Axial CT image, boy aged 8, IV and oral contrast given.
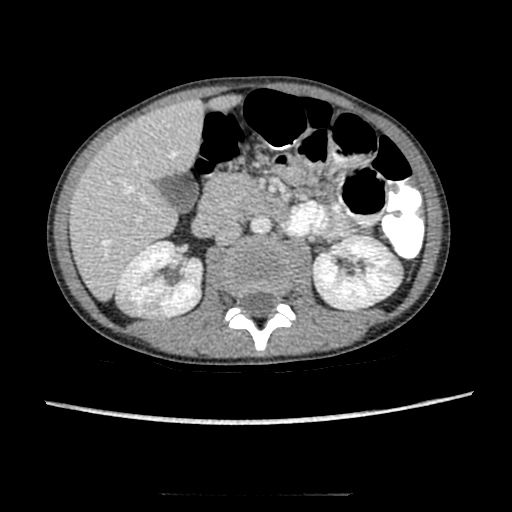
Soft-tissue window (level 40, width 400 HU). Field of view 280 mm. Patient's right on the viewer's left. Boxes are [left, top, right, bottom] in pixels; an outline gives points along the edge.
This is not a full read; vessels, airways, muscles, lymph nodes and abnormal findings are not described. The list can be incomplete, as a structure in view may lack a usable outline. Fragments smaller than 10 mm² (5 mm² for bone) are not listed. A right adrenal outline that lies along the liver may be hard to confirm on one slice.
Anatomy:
- Liver: outline 226,94 240,94 241,99 228,110 204,109 199,145 191,165 185,171 160,175 151,181 176,215 173,229 138,249 119,272 111,296 105,301 96,299 78,272 69,229 72,199 84,172 107,142 142,116 182,102 194,99 208,102; 45.7 cm²
- Right kidney: outline 164,240 172,242 192,260 196,259 202,264 201,293 198,300 190,309 174,316 145,318 126,313 116,300 122,275 140,252; 15.3 cm²
- Gallbladder: outline 182,174 190,175 195,179 198,187 198,195 194,204 188,211 184,213 178,213 157,189 153,181 165,176; 3.7 cm²
- Large intestine: outline 254,88 271,88 328,102 333,105 331,122 326,127 308,127 287,147 253,151 220,161 207,175 195,175 191,169 202,149 206,113 223,114 236,110; outline 378,128 405,156 421,187 424,233 418,252 411,257 400,254 382,229 389,188 385,178 372,168 377,155; 31.6 cm²
- Duodenum: outline 253,204 275,205 283,208 288,213 288,215 285,218 276,218 265,214 250,214 234,221 215,234 204,238 198,237 192,231 192,225 194,221 200,217 226,214 239,208; 4.0 cm²
- Pancreas: outline 225,173 244,175 251,185 248,196 240,204 230,209 213,213 199,213 199,201 206,183 211,178; 4.9 cm²
- Small intestine: outline 341,108 364,118 376,132 377,144 368,166 385,184 386,199 381,218 370,230 332,243 285,236 281,225 291,214 295,193 272,169 270,159 294,146 309,130 329,129; 31.8 cm²
- Left kidney: outline 353,236 370,236 382,243 400,262 403,277 387,297 359,309 344,310 332,306 321,296 314,284 312,269 319,254; 15.3 cm²
- Bones: outline 280,304 288,306 294,314 295,318 290,320 291,323 288,327 282,326 274,329 270,333 266,345 262,350 256,349 254,340 251,334 246,329 231,328 229,326 229,321 225,318 226,314 230,309 238,308 239,313 250,320 254,326 261,331 265,328 269,320 279,312 276,308
- Skin surface: outline 219,77 293,77 319,82 385,112 420,144 445,194 449,212 449,249 435,290 407,322 364,347 325,359 259,366 190,365 151,357 119,345 92,329 72,309 54,277 46,235 51,199 70,158 96,129 138,102 180,84